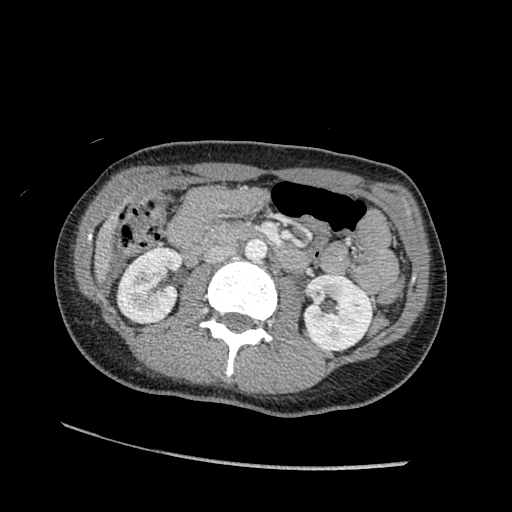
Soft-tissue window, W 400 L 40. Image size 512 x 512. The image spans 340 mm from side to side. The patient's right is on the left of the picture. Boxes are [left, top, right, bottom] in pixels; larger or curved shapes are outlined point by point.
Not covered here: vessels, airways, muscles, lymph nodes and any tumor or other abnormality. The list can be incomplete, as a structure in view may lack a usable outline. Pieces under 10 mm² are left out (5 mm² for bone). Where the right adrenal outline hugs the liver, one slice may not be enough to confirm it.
CT, axial slice, girl aged 16, with intravenous contrast.
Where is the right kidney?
Outline 157,247 170,248 181,258 177,269 174,272 168,271 154,285 155,288 172,285 175,288 176,299 168,313 159,321 138,323 129,319 120,310 117,301 118,289 128,266 147,251.
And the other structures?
Liver: outline 119,204 123,204 123,206 119,211 111,235 107,274 105,280 101,284 99,284 96,279 94,263 96,238 104,222
Large bowel: outline 144,192 165,192 169,196 169,212 164,229 164,240 129,259 119,259 113,253 113,242 120,214 131,200; outline 378,311 380,311 388,319 389,324 373,336 366,338 366,335; outline 402,274 405,275 405,282 398,296 390,303 378,302 376,299 377,296 381,292 393,285
Small bowel: outline 281,180 350,194 378,209 390,229 389,249 395,254 399,268 396,278 375,295 370,295 349,275 320,270 306,251 312,240 311,233 296,220 273,210 210,221 190,245 177,247 168,242 168,226 192,187 203,184 223,188 268,187
Duodenum: outline 213,226 252,226 258,228 275,245 292,245 298,248 308,256 310,262 305,270 300,273 288,271 280,264 274,251 265,240 252,237 232,244 212,245 200,255 194,265 189,267 182,253 193,248
Vertebral canal: [222, 312, 251, 332]
Left kidney: outline 327,274 344,276 357,285 366,294 371,305 371,319 362,336 353,344 338,351 324,349 313,342 304,322 305,311 313,303 307,294 307,287 313,279
Bone: [88, 234, 91, 238]; outline 212,319 218,323 223,324 234,333 242,333 248,329 261,328 271,337 271,339 266,340 262,337 255,344 242,344 238,348 233,359 233,372 230,375 228,375 226,371 227,360 229,355 229,346 221,338 215,338 208,327 202,327 200,325 202,322 206,322; outline 234,262 257,266 273,282 276,306 271,315 265,319 256,319 238,311 220,312 210,304 207,294 212,278 221,268
Body surface (skin): outline 186,140 248,140 321,148 388,164 411,179 427,206 441,246 447,293 433,342 421,363 404,382 380,399 360,407 307,417 275,417 223,403 137,391 101,372 80,352 62,319 54,286 54,255 62,226 80,197 113,163 149,146